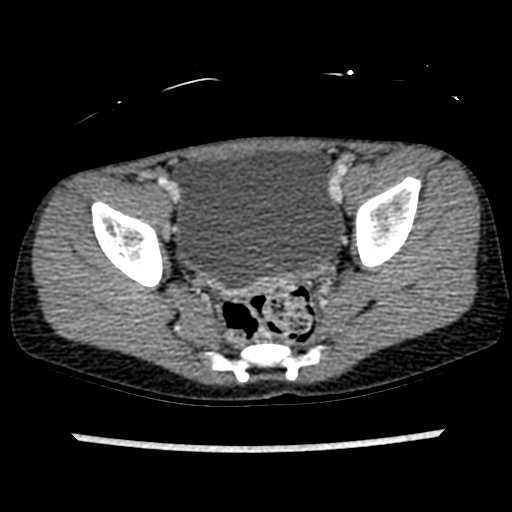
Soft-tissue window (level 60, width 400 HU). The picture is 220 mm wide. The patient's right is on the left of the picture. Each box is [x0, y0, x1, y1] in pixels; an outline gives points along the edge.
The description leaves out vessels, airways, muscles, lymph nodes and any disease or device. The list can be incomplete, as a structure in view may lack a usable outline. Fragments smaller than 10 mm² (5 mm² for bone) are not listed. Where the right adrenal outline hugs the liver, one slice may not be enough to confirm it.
Axial CT, girl aged 4, with intravenous and oral contrast.
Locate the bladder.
Outline 288,151 323,151 331,158 328,193 343,222 334,258 312,270 269,271 241,286 221,283 198,269 187,258 179,241 177,218 182,189 174,181 174,167 185,160 217,164 259,153.
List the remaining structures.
- Rectum: outline 285,275 309,276 315,284 318,324 314,339 306,344 276,340 230,344 220,328 218,311 210,299 210,288 218,286 247,290 261,280
- Bone: outline 96,202 102,202 124,215 139,220 154,231 162,259 161,277 155,285 145,286 132,279 116,267 105,254 93,225 92,206; outline 263,343 286,346 289,349 288,356 298,361 311,350 321,346 319,350 319,359 316,363 301,365 297,369 297,375 294,379 288,379 286,377 288,369 282,364 281,360 270,365 248,361 247,366 244,369 248,378 245,381 240,381 230,369 213,369 212,356 207,353 217,354 227,361 235,363 244,359 241,353 245,348; outline 407,177 412,177 420,183 411,229 399,249 388,259 375,266 364,265 356,244 357,212 368,200
- Body surface (skin): outline 268,135 416,142 438,148 463,163 476,177 488,199 510,279 510,302 493,341 463,359 370,389 321,397 239,402 198,401 149,393 47,363 23,349 11,323 12,281 28,225 38,205 54,185 76,172 113,162 215,140